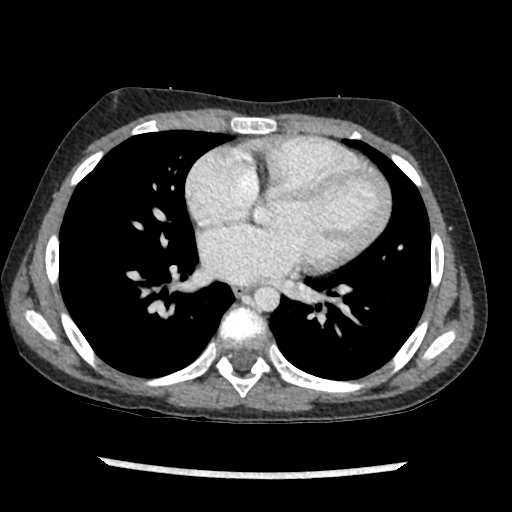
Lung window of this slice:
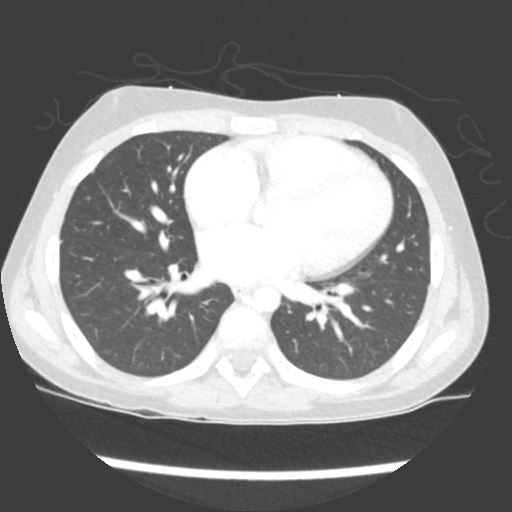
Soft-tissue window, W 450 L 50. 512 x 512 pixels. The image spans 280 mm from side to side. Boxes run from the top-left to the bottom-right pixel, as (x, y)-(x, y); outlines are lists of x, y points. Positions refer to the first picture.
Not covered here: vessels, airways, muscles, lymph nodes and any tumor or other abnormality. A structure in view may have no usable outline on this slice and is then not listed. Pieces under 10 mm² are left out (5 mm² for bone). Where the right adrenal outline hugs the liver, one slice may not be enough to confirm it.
Transverse CT slice, male, 9 years old, IV contrast given.
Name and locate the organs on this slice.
Vertebral canal: (231, 348)-(255, 370)
Right lung: outline (172, 130) (228, 137) (204, 151) (191, 164) (183, 182) (185, 211) (193, 230) (197, 262) (193, 270) (186, 271) (184, 276) (178, 265) (171, 263) (167, 266) (168, 280) (151, 285) (137, 283) (145, 283) (148, 279) (136, 269) (127, 269) (123, 273) (139, 290) (139, 300) (152, 298) (145, 306) (145, 312) (156, 314) (160, 321) (167, 320) (176, 312) (176, 302) (168, 304) (168, 299) (177, 292) (195, 294) (220, 282) (229, 287) (233, 300) (193, 360) (170, 373) (145, 377) (121, 371) (107, 363) (75, 322) (60, 288) (60, 229) (76, 187) (111, 150) (139, 134) with a hole (153, 205) (172, 221) (169, 224) (159, 222) (151, 214) with a hole (123, 215) (142, 221) (146, 230) (140, 232) with a hole (162, 230) (170, 240) (166, 250) (157, 239)
Left lung: outline (354, 141) (380, 152) (417, 189) (429, 225) (429, 283) (419, 318) (407, 338) (384, 363) (360, 377) (332, 379) (309, 373) (289, 361) (278, 345) (270, 319) (285, 297) (308, 306) (310, 311) (305, 318) (315, 319) (321, 330) (328, 319) (329, 306) (357, 326) (369, 327) (354, 315) (346, 302) (346, 297) (355, 289) (352, 285) (342, 281) (315, 289) (309, 284) (337, 276) (353, 266) (384, 233) (392, 217) (394, 198) (390, 182) (373, 159) (351, 144) with a hole (332, 320) (338, 323) (342, 340) (335, 334)
Heart: outline (280, 133) (323, 136) (365, 157) (389, 188) (387, 222) (366, 247) (326, 272) (306, 277) (282, 275) (253, 285) (226, 283) (201, 266) (195, 227) (185, 200) (188, 173) (201, 156) (231, 140) (241, 136)
Esophagus: (232, 286)-(255, 297)
Bone: outline (27, 311) (33, 311) (39, 314) (55, 335) (55, 339) (48, 339) (35, 329) (26, 318); (45, 236)-(58, 282); outline (62, 314) (65, 314) (72, 321) (88, 343) (93, 353) (93, 365) (86, 361) (73, 346) (64, 329) (62, 323); outline (98, 152) (101, 152) (101, 156) (93, 168) (80, 180) (73, 184) (71, 182) (71, 179) (75, 171) (85, 160); (132, 120)-(157, 133); outline (212, 343) (214, 344) (215, 348) (215, 355) (209, 365) (201, 374) (190, 379) (186, 379) (167, 385) (150, 385) (148, 383) (153, 380) (157, 380) (173, 374) (189, 366) (196, 361); outline (223, 357) (227, 359) (232, 367) (231, 374) (240, 379) (252, 378) (255, 375) (254, 373) (252, 373) (251, 369) (258, 358) (261, 358) (269, 367) (269, 369) (261, 373) (254, 384) (242, 397) (231, 382) (220, 372) (216, 365); (221, 308)-(263, 342); (232, 118)-(275, 133); outline (272, 345) (276, 347) (281, 355) (290, 364) (307, 374) (325, 380) (357, 384) (359, 385) (359, 387) (357, 389) (347, 392) (329, 392) (303, 387) (287, 381) (282, 377) (270, 356) (270, 348); (351, 132)-(360, 138); outline (393, 155) (399, 156) (405, 160) (416, 171) (420, 179) (419, 185) (416, 184) (394, 162) (392, 159); outline (424, 322) (426, 323) (426, 329) (420, 344) (412, 356) (400, 368) (395, 371) (395, 356) (413, 332); outline (450, 331) (454, 334) (453, 340) (444, 349) (433, 357) (425, 358) (424, 354) (432, 343) (438, 337); (431, 234)-(444, 285)
Body surface (skin): outline (132, 87) (187, 90) (258, 102) (331, 96) (375, 98) (393, 102) (410, 112) (429, 132) (447, 160) (481, 263) (487, 320) (479, 349) (469, 364) (447, 386) (413, 409) (379, 417) (315, 423) (226, 423) (119, 409) (66, 391) (45, 378) (24, 358) (14, 338) (1, 298) (1, 265) (42, 175) (63, 138) (102, 97) (114, 90)